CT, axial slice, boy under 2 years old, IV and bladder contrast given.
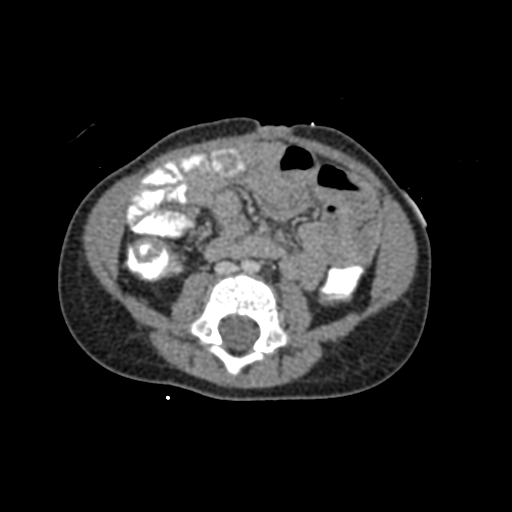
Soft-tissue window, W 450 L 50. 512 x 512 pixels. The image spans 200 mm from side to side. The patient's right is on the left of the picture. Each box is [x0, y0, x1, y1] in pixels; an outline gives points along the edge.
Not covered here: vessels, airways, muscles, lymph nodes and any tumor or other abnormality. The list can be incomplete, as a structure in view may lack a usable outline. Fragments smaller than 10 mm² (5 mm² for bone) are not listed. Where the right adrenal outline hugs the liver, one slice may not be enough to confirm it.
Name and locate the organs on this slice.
Large intestine at [123, 237, 183, 281]; [317, 264, 363, 307]. The small intestine is at outline 260,140 303,146 358,174 375,188 381,200 381,230 377,249 367,268 361,263 331,264 317,287 309,292 298,282 283,277 275,260 244,257 206,261 202,256 205,247 218,234 214,219 205,208 199,213 195,227 177,240 137,234 128,229 124,213 126,206 150,169 188,154. Bones: outline 240,275 260,281 270,289 275,300 278,325 285,334 286,341 268,353 263,352 261,359 246,363 234,374 210,350 213,345 202,341 191,328 204,312 214,287 223,279 with a hole 235,312 248,315 260,326 260,336 253,346 254,351 242,358 230,356 219,346 222,342 217,330 218,322 225,315. Skin surface: outline 222,119 249,119 286,126 313,125 343,133 361,145 417,205 425,221 430,248 426,317 411,354 385,380 351,394 327,398 230,400 118,374 94,360 73,337 59,299 59,262 69,224 80,203 102,179 160,139 192,125.